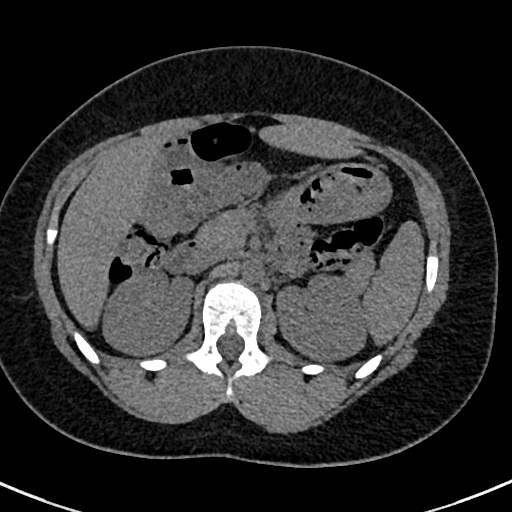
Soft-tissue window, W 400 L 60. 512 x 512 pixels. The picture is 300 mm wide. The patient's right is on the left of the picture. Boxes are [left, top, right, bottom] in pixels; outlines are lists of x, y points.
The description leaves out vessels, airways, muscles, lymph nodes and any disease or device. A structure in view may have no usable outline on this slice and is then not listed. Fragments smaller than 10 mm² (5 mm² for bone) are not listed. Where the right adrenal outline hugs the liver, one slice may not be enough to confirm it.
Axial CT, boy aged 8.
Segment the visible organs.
Vertebral canal at [217, 332, 244, 360]. Liver at outline 164,131 169,135 151,161 147,186 137,214 107,262 103,280 104,303 97,325 90,330 72,311 60,282 58,258 66,212 99,159 123,144; [260, 124, 357, 158]. Spleen at outline 410,219 417,224 423,240 423,276 419,297 405,325 389,342 378,345 370,333 364,295 380,267 386,249 400,228. Stomach: outline 341,163 367,165 383,172 391,185 388,202 368,215 327,223 305,223 282,212 281,200 288,190 312,174. The pancreas is at [198, 208, 254, 249]; outline 369,253 373,256 375,264 373,271 367,280 363,291 361,292 346,275 345,271 352,267 364,255. Duodenum at outline 189,240 196,241 200,245 200,249 190,257 184,271 182,273 172,273 164,269 162,264 168,253 180,243; [226, 251, 264, 258]. Small bowel: outline 180,131 186,133 188,149 199,162 206,165 257,162 268,169 270,176 255,195 215,209 190,231 161,237 141,224 138,217 148,193 156,156 163,144; outline 271,195 278,197 279,211 285,218 307,226 311,232 310,241 303,254 309,269 298,277 288,277 278,273 266,259 256,214 259,203. Large bowel: outline 136,226 142,227 160,240 169,242 171,246 161,258 159,268 138,273 115,285 109,285 106,282 106,276 110,260 129,231; [189, 120, 253, 162]; outline 376,215 383,217 385,228 381,238 373,247 362,253 351,265 342,269 315,270 312,268 306,258 306,252 317,237 328,238 330,234 341,227 349,227 356,220. The right kidney is at outline 152,272 164,273 173,278 187,277 193,281 188,321 179,338 166,350 150,356 124,353 112,347 104,338 102,321 106,304 121,284. Left kidney: outline 316,275 340,276 350,283 359,296 365,323 365,342 353,355 335,360 310,358 296,351 280,330 278,292 286,286 303,287. Bone: [48, 229, 56, 243]; outline 76,333 80,335 94,351 98,359 96,363 88,359 81,351 75,338; [141, 359, 165, 370]; outline 229,283 238,283 247,288 255,295 260,307 256,343 258,349 266,356 267,362 260,371 248,376 235,376 242,367 239,357 244,350 245,342 237,331 233,317 229,319 224,332 215,343 221,356 215,365 220,375 203,371 187,357 196,352 204,342 203,308 206,296 218,284; [302, 365, 322, 374]; [356, 356, 381, 377]; [426, 256, 437, 290]. Body surface (skin) at outline 246,45 293,48 329,56 394,85 419,103 449,134 471,166 487,200 498,256 496,320 487,367 471,397 450,421 421,442 393,455 352,465 285,467 224,457 151,459 111,453 84,445 51,427 21,399 1,374 0,201 24,162 80,105 130,72 191,50.